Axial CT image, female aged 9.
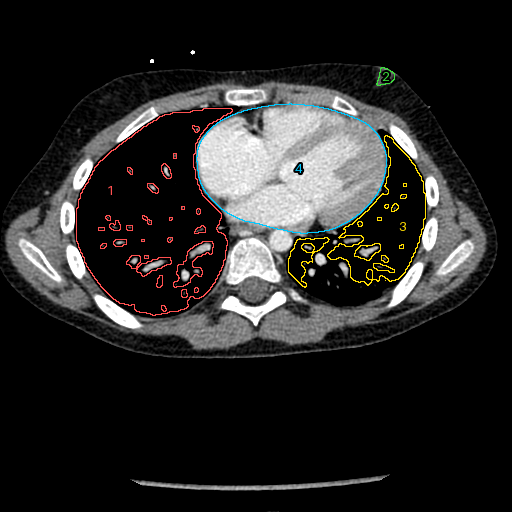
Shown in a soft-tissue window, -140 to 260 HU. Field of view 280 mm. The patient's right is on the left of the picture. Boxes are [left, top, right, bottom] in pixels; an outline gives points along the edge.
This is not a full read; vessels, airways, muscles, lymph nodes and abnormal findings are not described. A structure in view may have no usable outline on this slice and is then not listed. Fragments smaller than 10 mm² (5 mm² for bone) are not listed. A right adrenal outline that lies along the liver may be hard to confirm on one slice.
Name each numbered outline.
1: right lung
2: left nipple area
3: left lung
4: heart
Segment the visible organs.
[{"structure": "vertebral canal", "location": ["outline 252,277 259,278 265,284 265,294 258,301 248,301 243,297 241,293 242,283 248,278"]},
{"structure": "right lung", "location": ["outline 203,108 232,109 207,126 195,144 193,155 199,188 221,213 216,228 227,240 225,259 210,289 199,298 191,296 186,308 155,315 139,312 133,304 113,299 86,266 76,241 78,199 98,162 143,126 164,114 with a hole 164,163 170,170 169,178 161,170 with a hole 203,241 211,241 213,246 210,254 206,252 192,261 193,267 201,269 201,275 194,274 189,282 175,287 173,283 179,278 177,266 186,260 191,248 with a hole 132,255 140,257 135,268 126,263 with a hole 159,257 169,257 171,262 143,276 136,270 142,263"]},
{"structure": "left lung", "location": ["outline 324,237 327,237 329,239 327,242 323,244 323,246 319,250 315,251 312,254 312,262 310,261 307,263 303,261 301,263 305,269 304,275 301,278 301,280 306,283 306,286 304,287 288,272 288,258 290,255 290,251 294,247 296,240 299,238 313,239 with a hole 304,243 310,243 314,247 313,250 311,252 307,252 304,250 301,247", "outline 385,135 391,137 409,157 421,176 425,218 419,242 405,272 391,281 381,275 378,281 373,279 367,285 350,277 350,267 345,259 330,259 327,254 339,243 351,246 363,239 360,235 338,237 345,231 345,226 366,211 382,193 388,192 384,185 390,158 with a hole 375,243 380,245 380,249 368,260 354,255 361,245 with a hole 374,263 385,265 394,271 378,270 373,266"]},
{"structure": "heart", "location": ["outline 289,103 328,108 357,118 368,124 383,144 386,167 377,194 359,214 335,228 300,233 244,221 221,209 200,183 197,149 213,125 243,110"]},
{"structure": "esophagus", "location": ["[230, 224, 261, 234]"]},
{"structure": "left nipple area", "location": ["[376, 67, 394, 85]"]},
{"structure": "bone", "location": ["outline 21,240 30,241 43,254 49,264 59,276 59,281 49,281 44,276 40,268 25,256 20,246", "outline 65,202 68,202 72,205 74,211 73,227 67,233 65,233 62,230 60,225 60,212 62,205", "outline 69,245 77,249 84,265 84,273 79,278 73,273 68,263 66,249", "outline 86,160 89,160 91,162 91,169 82,186 76,189 73,186 73,179 75,173", "outline 97,295 106,298 127,312 137,321 139,326 132,328 114,321 97,304 95,300 95,296", "outline 152,107 157,114 153,118 141,125 123,139 119,141 117,140 119,135 133,120", "outline 276,292 281,292 285,296 285,301 264,313 259,318 256,324 254,324 247,316 222,307 223,302 230,296 236,298 244,306 262,306", "outline 242,89 262,91 266,97 266,100 261,103 247,104 230,103 227,100 226,94 229,91", "outline 250,238 258,240 271,251 275,269 279,275 278,280 271,281 257,275 249,275 237,283 230,283 228,281 228,275 230,272 229,256 234,247 241,240 247,241", "[332, 95, 355, 114]", "outline 391,126 399,128 410,139 415,148 417,155 416,157 412,157 397,142 391,133", "outline 418,262 422,264 422,270 418,280 402,300 394,305 390,305 395,288 408,271", "outline 432,218 434,218 437,222 437,233 434,244 428,250 424,247 422,235 426,224", "[426, 177, 438, 205]", "outline 468,241 472,245 469,254 451,270 445,273 438,273 442,264 451,253 461,244"]},
{"structure": "body surface (skin)", "location": ["outline 316,63 366,64 397,74 428,106 469,171 493,221 497,247 488,275 460,305 397,336 360,347 271,357 177,358 137,353 97,339 41,311 1,277 1,214 65,118 87,94 120,76 148,70 262,70"]}]